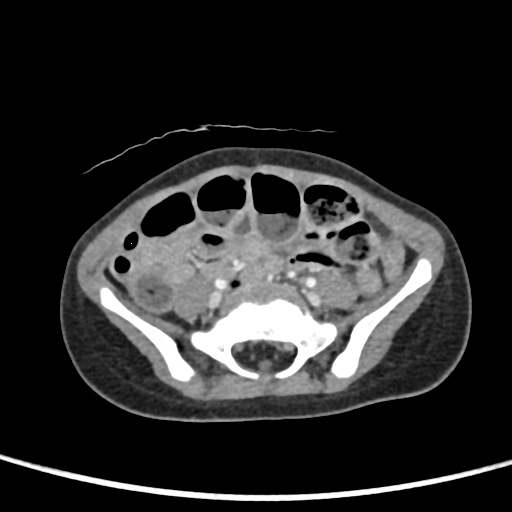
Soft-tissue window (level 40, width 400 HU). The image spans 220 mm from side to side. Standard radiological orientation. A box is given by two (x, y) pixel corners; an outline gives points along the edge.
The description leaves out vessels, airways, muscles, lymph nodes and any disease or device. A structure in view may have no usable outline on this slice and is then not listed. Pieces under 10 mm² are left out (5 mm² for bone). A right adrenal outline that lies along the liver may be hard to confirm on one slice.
CT, axial slice, girl aged 2, with contrast.
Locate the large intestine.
Outline (150, 273) (155, 273) (161, 276) (167, 280) (173, 288) (173, 302) (168, 309) (161, 312) (149, 311) (138, 301) (136, 297) (136, 288) (138, 280) (142, 276); outline (249, 172) (265, 172) (297, 183) (331, 183) (356, 196) (362, 204) (363, 217) (381, 238) (393, 234) (400, 237) (403, 270) (398, 279) (392, 283) (387, 280) (379, 256) (361, 264) (350, 264) (337, 259) (314, 241) (278, 245) (253, 233) (232, 233) (198, 223) (188, 223) (163, 237) (149, 237) (141, 232) (140, 222) (144, 214) (167, 196) (192, 188) (218, 174); outline (357, 269) (375, 270) (379, 274) (383, 285) (383, 289) (372, 295) (364, 295) (359, 290) (356, 282) (355, 271); 29.0 cm².
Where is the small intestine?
Outline (190, 225) (237, 236) (255, 236) (277, 247) (313, 243) (346, 267) (343, 270) (304, 267) (279, 271) (249, 286) (231, 290) (225, 278) (204, 280) (200, 269) (209, 263) (226, 261) (239, 273) (246, 266) (244, 260) (239, 256) (230, 259) (225, 255) (207, 259) (200, 253) (200, 246) (195, 244) (184, 254) (193, 270) (191, 276) (175, 285) (157, 272) (145, 272) (136, 280) (133, 296) (110, 270) (112, 253) (128, 231) (137, 229) (145, 238) (163, 239); 15.6 cm².
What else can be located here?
- Bones: outline (102, 288) (107, 288) (126, 309) (163, 332) (174, 342) (177, 352) (193, 371) (193, 374) (187, 380) (180, 380) (173, 377) (164, 357) (155, 344) (130, 321) (102, 304) (100, 296); outline (277, 299) (297, 306) (304, 315) (308, 313) (318, 324) (331, 324) (336, 330) (334, 338) (308, 357) (292, 374) (285, 377) (276, 375) (286, 370) (296, 358) (298, 348) (290, 341) (258, 338) (236, 342) (231, 346) (230, 353) (237, 365) (257, 374) (256, 378) (240, 375) (193, 344) (193, 334) (209, 332) (218, 321) (242, 303) (264, 305); outline (421, 259) (427, 260) (430, 265) (430, 278) (399, 301) (374, 326) (362, 346) (354, 372) (347, 377) (338, 377) (332, 371) (332, 366) (337, 357) (347, 347) (354, 327) (360, 320) (386, 304) (400, 291) (409, 280)
- Skin surface: outline (226, 146) (286, 147) (328, 156) (426, 208) (443, 222) (457, 243) (467, 271) (471, 322) (467, 343) (458, 363) (439, 384) (414, 396) (323, 417) (207, 424) (158, 420) (128, 412) (101, 397) (85, 382) (68, 354) (60, 324) (62, 281) (75, 244) (101, 216) (151, 178) (195, 154)